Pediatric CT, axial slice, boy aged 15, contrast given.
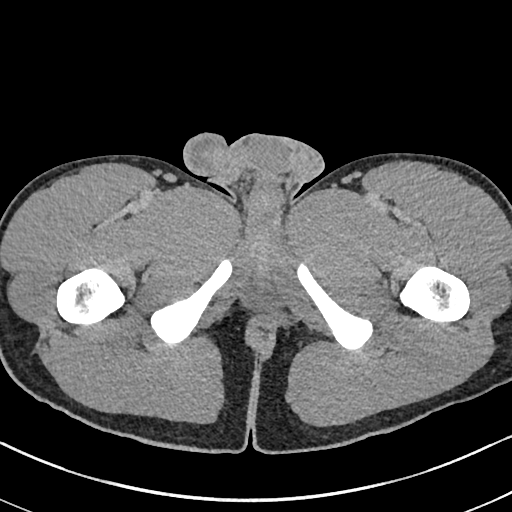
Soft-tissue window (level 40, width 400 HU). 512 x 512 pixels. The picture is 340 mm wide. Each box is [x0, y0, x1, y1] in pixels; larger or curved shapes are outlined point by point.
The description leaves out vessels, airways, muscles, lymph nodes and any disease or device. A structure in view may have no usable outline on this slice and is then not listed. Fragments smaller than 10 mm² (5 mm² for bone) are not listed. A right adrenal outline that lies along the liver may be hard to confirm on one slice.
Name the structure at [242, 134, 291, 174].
Gonad.
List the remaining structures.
Bone: outline 91,268 105,272 116,283 124,297 124,301 117,309 97,322 91,324 69,322 60,315 57,308 58,288 67,279; outline 223,260 228,260 231,265 231,273 228,278 213,293 197,323 188,335 179,342 168,344 152,327 152,315 166,306 188,298 202,286; outline 301,264 308,269 318,285 343,310 358,318 369,321 372,327 371,334 360,347 348,349 336,339 322,313 298,277 297,271; outline 428,266 439,268 464,283 470,301 466,312 460,318 442,322 431,320 402,302 400,294 409,279 420,268
Body surface (skin): outline 204,133 228,140 249,134 292,138 313,148 329,168 376,154 407,152 450,158 486,176 511,203 511,382 390,433 344,447 282,455 269,455 253,449 238,453 192,453 145,445 90,427 23,390 0,362 1,212 34,178 61,164 112,154 147,156 175,164 181,159 187,143